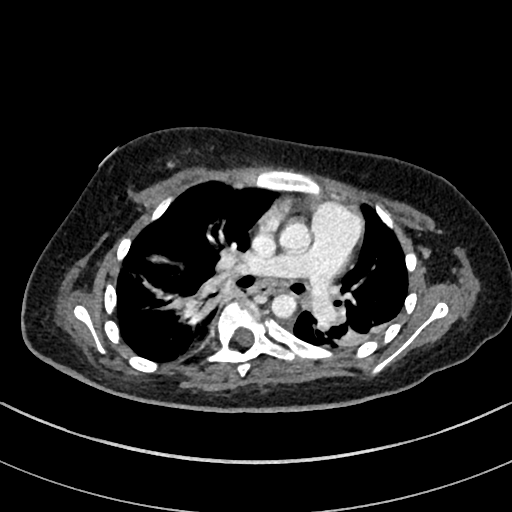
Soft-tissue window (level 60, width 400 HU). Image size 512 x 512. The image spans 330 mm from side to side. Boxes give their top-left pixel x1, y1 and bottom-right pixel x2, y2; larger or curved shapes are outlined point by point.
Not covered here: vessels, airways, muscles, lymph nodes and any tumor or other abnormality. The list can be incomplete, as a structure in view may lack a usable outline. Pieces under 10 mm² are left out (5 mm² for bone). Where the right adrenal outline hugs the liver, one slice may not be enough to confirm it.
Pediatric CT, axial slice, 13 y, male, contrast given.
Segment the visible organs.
The right lung is at outline [207, 183, 221, 184, 235, 192, 249, 189, 260, 192, 261, 214, 245, 233, 247, 246, 244, 249, 226, 237, 225, 218, 218, 217, 207, 225, 204, 235, 217, 253, 217, 259, 213, 263, 213, 272, 192, 293, 160, 287, 141, 273, 132, 274, 158, 301, 151, 309, 165, 312, 174, 320, 176, 327, 186, 326, 192, 335, 187, 347, 174, 358, 164, 361, 149, 359, 138, 354, 122, 335, 117, 288, 124, 259, 138, 236, 179, 196] with a hole [156, 250, 181, 259, 186, 268, 181, 272, 175, 266, 154, 265, 147, 261, 145, 257]; x1=212 y1=226 x2=218 y2=234. Vertebral canal: x1=235 y1=328 x2=253 y2=347. Heart at outline [311, 196, 339, 198, 359, 210, 364, 223, 359, 248, 345, 268, 331, 277, 314, 280, 282, 277, 265, 268, 257, 258, 252, 244, 254, 228, 271, 208, 277, 207, 287, 213]. Esophagus: x1=255 y1=283 x2=275 y2=294. The thymus is at x1=280 y1=199 x2=297 y2=211. Left lung at outline [363, 206, 371, 208, 391, 230, 403, 252, 408, 285, 401, 309, 391, 319, 372, 326, 364, 333, 350, 327, 329, 343, 315, 345, 304, 341, 293, 330, 298, 316, 304, 311, 313, 316, 315, 326, 322, 332, 346, 321, 346, 303, 354, 298, 350, 291, 342, 290, 341, 280, 355, 265, 362, 245, 365, 230]. Bone at outline [76, 306, 82, 306, 88, 313, 97, 339, 104, 350, 103, 353, 97, 348, 94, 336, 88, 326, 76, 317, 74, 313, 74, 309]; x1=104 y1=285 x2=116 y2=313; x1=104 y1=321 x2=118 y2=343; x1=117 y1=239 x2=130 y2=259; x1=130 y1=356 x2=156 y2=372; x1=152 y1=199 x2=170 y2=219; outline [232, 303, 237, 303, 241, 310, 246, 310, 258, 324, 263, 326, 264, 336, 284, 351, 291, 352, 292, 349, 269, 333, 269, 329, 265, 324, 266, 321, 272, 320, 299, 340, 322, 348, 330, 355, 308, 358, 295, 354, 292, 359, 285, 359, 260, 352, 255, 357, 245, 361, 210, 361, 209, 358, 223, 347, 218, 322, 225, 308] with a hole [240, 325, 249, 328, 255, 339, 253, 345, 243, 354, 229, 350, 227, 347, 233, 331]; x1=238 y1=364 x2=249 y2=375; x1=257 y1=172 x2=318 y2=193; x1=358 y1=342 x2=376 y2=357; outline [440, 302, 443, 302, 447, 306, 447, 313, 443, 317, 433, 319, 429, 322, 400, 352, 378, 371, 374, 371, 374, 369, 379, 364, 396, 352, 412, 336, 417, 329, 430, 317, 435, 307]; x1=376 y1=206 x2=392 y2=226; x1=384 y1=324 x2=399 y2=342; x1=405 y1=293 x2=416 y2=313; x1=406 y1=254 x2=416 y2=270. Body surface (skin): outline [180, 126, 219, 127, 382, 154, 439, 175, 484, 218, 510, 258, 510, 323, 464, 361, 408, 390, 358, 405, 318, 411, 226, 414, 149, 405, 100, 391, 46, 365, 26, 345, 20, 324, 26, 285, 38, 258, 102, 161, 114, 149, 144, 134].